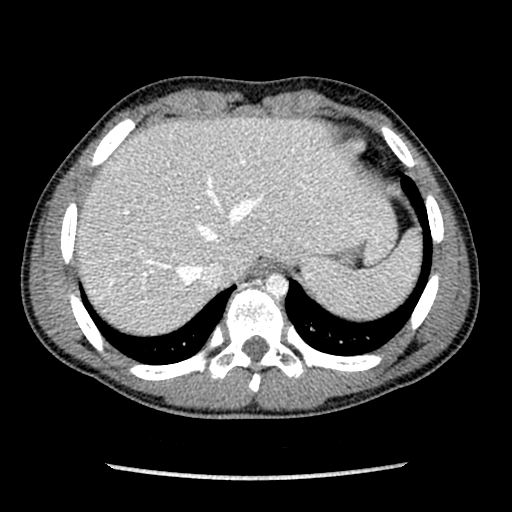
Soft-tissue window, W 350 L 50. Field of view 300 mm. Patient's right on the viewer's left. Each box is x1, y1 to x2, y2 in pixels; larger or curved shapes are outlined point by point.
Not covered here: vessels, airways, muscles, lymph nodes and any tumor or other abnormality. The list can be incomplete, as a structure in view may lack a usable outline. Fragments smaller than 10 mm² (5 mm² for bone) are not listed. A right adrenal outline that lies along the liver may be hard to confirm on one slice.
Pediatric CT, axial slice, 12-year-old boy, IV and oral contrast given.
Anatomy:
[{"structure": "spinal canal", "location": ["outline [254, 335, 259, 335, 263, 337, 270, 346, 265, 354, 259, 359, 253, 359, 241, 350, 242, 344, 249, 337]"]},
{"structure": "right lung", "location": ["outline [223, 292, 227, 292, 227, 298, 221, 316, 201, 346, 183, 359, 167, 363, 142, 361, 122, 351, 106, 336, 108, 331, 143, 340, 167, 336, 189, 324]"]},
{"structure": "left lung", "location": ["outline [405, 177, 414, 184, 425, 209, 431, 246, 429, 270, 415, 304, 401, 326, 383, 343, 372, 349, 355, 353, 334, 353, 314, 347, 298, 332, 286, 310, 286, 297, 292, 282, 297, 283, 307, 298, 321, 310, 348, 324, 369, 324, 381, 320, 403, 306, 413, 294, 424, 264, 424, 228, 412, 200, 402, 186]"]},
{"structure": "heart", "location": ["outline [346, 125, 351, 125, 357, 128, 369, 138, 377, 154, 377, 157, 374, 161, 357, 162, 349, 160, 342, 155, 337, 143, 337, 134]"]},
{"structure": "esophagus", "location": ["x1=259 y1=260 x2=282 y2=274"]},
{"structure": "liver", "location": ["outline [252, 117, 309, 120, 330, 126, 335, 132, 340, 155, 364, 180, 385, 194, 397, 223, 393, 248, 371, 265, 363, 260, 365, 242, 330, 252, 306, 252, 298, 263, 281, 263, 261, 255, 249, 267, 245, 277, 237, 282, 231, 281, 223, 263, 212, 262, 203, 268, 199, 280, 214, 290, 214, 295, 179, 327, 160, 334, 135, 334, 111, 324, 96, 310, 86, 293, 77, 255, 80, 217, 105, 162, 123, 144, 157, 125]"]},
{"structure": "spleen", "location": ["outline [413, 227, 421, 230, 419, 273, 406, 298, 388, 313, 367, 320, 347, 319, 330, 312, 307, 289, 301, 272, 301, 261, 305, 255, 315, 254, 355, 268, 370, 267, 385, 259, 406, 231]"]},
{"structure": "stomach", "location": ["outline [362, 243, 365, 244, 365, 247, 361, 261, 358, 264, 354, 266, 348, 265, 338, 260, 337, 254, 339, 251, 350, 246]"]},
{"structure": "bones", "location": ["outline [71, 204, 75, 205, 77, 213, 76, 231, 74, 236, 74, 245, 71, 257, 66, 262, 61, 250, 61, 229, 66, 210]", "outline [72, 295, 80, 301, 96, 327, 102, 341, 100, 350, 90, 342, 78, 325, 72, 311]", "outline [128, 119, 134, 124, 134, 126, 116, 148, 103, 161, 93, 165, 93, 156, 103, 138, 119, 123]", "outline [199, 354, 201, 354, 202, 358, 205, 361, 202, 370, 194, 369, 187, 373, 177, 375, 171, 378, 162, 380, 147, 380, 137, 376, 131, 371, 133, 367, 138, 365, 160, 366, 174, 364, 192, 358]", "outline [246, 290, 256, 290, 269, 296, 278, 308, 283, 323, 280, 343, 299, 359, 302, 372, 298, 376, 294, 374, 289, 376, 276, 365, 261, 363, 270, 346, 265, 338, 257, 334, 246, 339, 241, 346, 241, 350, 250, 360, 246, 366, 235, 365, 223, 377, 212, 376, 209, 368, 211, 361, 231, 343, 227, 323, 230, 306, 235, 296]", "x1=211 y1=328 x2=222 y2=346", "x1=249 y1=374 x2=259 y2=391", "outline [290, 327, 293, 328, 305, 344, 326, 356, 338, 358, 368, 355, 377, 356, 380, 359, 372, 367, 358, 371, 342, 371, 320, 365, 308, 365, 303, 353, 287, 338, 287, 332]", "outline [382, 128, 389, 129, 403, 142, 412, 157, 414, 162, 413, 165, 407, 165, 398, 157, 387, 142]", "outline [433, 276, 437, 276, 438, 280, 436, 295, 426, 316, 421, 323, 414, 328, 412, 327, 411, 321, 412, 314, 428, 282]", "outline [429, 196, 431, 196, 435, 200, 442, 217, 443, 236, 439, 241, 433, 238, 430, 229, 428, 212, 426, 207, 426, 201]"]},
{"structure": "skin surface", "location": ["outline [188, 75, 240, 80, 274, 80, 294, 76, 330, 78, 372, 93, 405, 122, 453, 187, 467, 217, 477, 254, 477, 315, 468, 337, 448, 360, 414, 383, 332, 413, 290, 419, 200, 419, 158, 411, 137, 403, 66, 365, 41, 343, 24, 312, 20, 270, 26, 233, 43, 189, 69, 152, 119, 100, 152, 82]"]}]